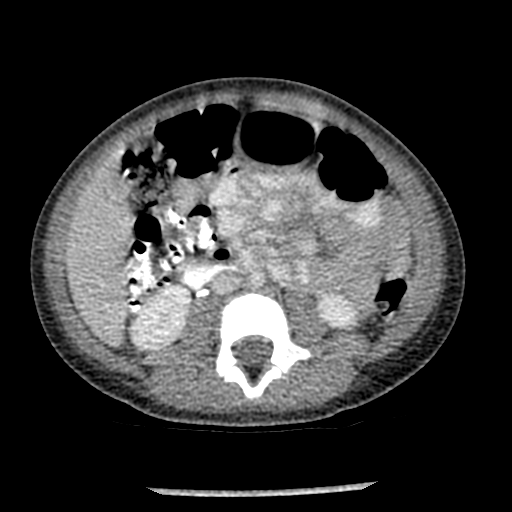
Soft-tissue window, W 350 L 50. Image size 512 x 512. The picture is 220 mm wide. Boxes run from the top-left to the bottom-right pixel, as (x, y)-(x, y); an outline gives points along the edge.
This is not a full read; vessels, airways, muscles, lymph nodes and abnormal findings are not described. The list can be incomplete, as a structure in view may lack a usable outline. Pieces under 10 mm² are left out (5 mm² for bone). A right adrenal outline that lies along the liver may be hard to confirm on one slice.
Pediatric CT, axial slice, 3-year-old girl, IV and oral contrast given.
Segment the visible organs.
Liver: outline (118, 148) (121, 149) (116, 161) (116, 183) (125, 320) (121, 341) (113, 347) (89, 329) (76, 309) (66, 269) (65, 248) (80, 191); area 15.5 cm²
Stomach: outline (256, 108) (285, 109) (311, 121) (317, 128) (316, 147) (312, 158) (301, 167) (290, 171) (270, 169) (246, 158) (236, 143) (236, 137) (243, 117); area 7.7 cm²
Duodenum: outline (220, 245) (267, 246) (293, 252) (306, 261) (310, 271) (309, 279) (306, 283) (286, 283) (269, 279) (264, 268) (255, 269) (243, 275) (237, 271) (228, 270) (219, 273) (197, 290) (187, 287) (181, 278) (181, 270) (185, 263); area 6.9 cm²
Small bowel: outline (234, 162) (278, 173) (311, 168) (327, 195) (356, 208) (365, 208) (387, 195) (395, 195) (405, 210) (410, 228) (407, 270) (380, 277) (368, 297) (368, 313) (361, 315) (356, 302) (344, 293) (322, 289) (316, 294) (309, 294) (304, 290) (303, 287) (312, 279) (313, 271) (303, 254) (277, 245) (222, 240) (217, 212) (208, 199) (208, 193) (223, 170); area 30.5 cm²
Large bowel: outline (220, 102) (239, 104) (245, 111) (234, 135) (235, 156) (222, 166) (206, 197) (214, 211) (219, 240) (212, 247) (201, 249) (180, 262) (171, 283) (151, 292) (131, 315) (118, 183) (119, 157) (130, 143) (160, 120) (190, 108); outline (322, 124) (344, 127) (360, 136) (376, 151) (392, 178) (392, 186) (387, 193) (368, 205) (356, 206) (338, 199) (320, 185) (314, 171) (314, 161); (371, 276)-(410, 321); area 40.6 cm²
Right kidney: outline (166, 286) (187, 288) (191, 293) (185, 326) (177, 339) (166, 347) (156, 350) (139, 348) (133, 344) (130, 326) (147, 299); area 5.3 cm²
Left kidney: (318, 292)-(359, 330); area 2.3 cm²
Bone: outline (251, 293) (268, 297) (277, 303) (286, 321) (289, 340) (307, 350) (309, 356) (296, 360) (280, 377) (270, 381) (260, 395) (250, 398) (238, 383) (226, 381) (218, 373) (216, 361) (222, 343) (220, 329) (224, 308) (235, 298) with a hole (252, 334) (269, 338) (274, 345) (270, 359) (273, 365) (254, 387) (248, 384) (243, 373) (235, 365) (236, 360) (230, 350) (235, 341)
Body surface (skin): outline (242, 76) (292, 80) (327, 91) (374, 119) (416, 156) (441, 189) (459, 229) (465, 264) (462, 300) (449, 334) (431, 359) (398, 386) (359, 407) (314, 422) (271, 427) (218, 427) (164, 421) (141, 413) (89, 384) (52, 346) (40, 322) (32, 294) (32, 237) (44, 202) (61, 174) (77, 154) (112, 122) (140, 104) (175, 88) (205, 80)